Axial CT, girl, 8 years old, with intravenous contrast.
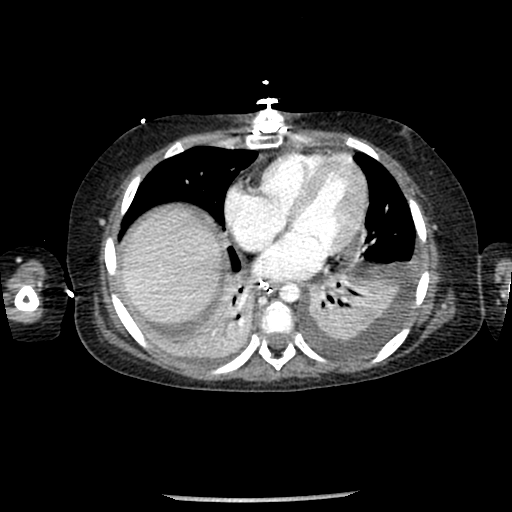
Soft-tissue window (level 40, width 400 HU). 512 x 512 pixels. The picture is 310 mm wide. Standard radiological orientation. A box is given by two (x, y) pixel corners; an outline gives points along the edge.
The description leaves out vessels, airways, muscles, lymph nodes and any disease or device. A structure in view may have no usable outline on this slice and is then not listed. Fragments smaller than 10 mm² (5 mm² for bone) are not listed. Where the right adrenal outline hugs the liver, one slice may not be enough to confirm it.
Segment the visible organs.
The liver is at outline (165, 208) (184, 210) (205, 223) (215, 236) (220, 253) (220, 280) (213, 299) (200, 315) (180, 324) (159, 323) (142, 315) (129, 299) (121, 277) (122, 254) (129, 234) (144, 218). The right lung is at outline (197, 146) (251, 150) (256, 153) (252, 162) (241, 169) (229, 184) (223, 198) (222, 221) (218, 221) (195, 203) (177, 199) (152, 205) (124, 226) (124, 217) (147, 175) (164, 160); (230, 250)-(238, 268). Heart: outline (318, 147) (344, 150) (359, 166) (368, 188) (367, 212) (361, 231) (332, 263) (305, 281) (283, 283) (266, 275) (250, 274) (228, 234) (224, 209) (227, 191) (245, 171) (271, 155). Esophagus at (253, 279)-(276, 295). The vertebral canal is at (267, 333)-(289, 349). Left lung at outline (357, 153) (365, 154) (380, 163) (395, 180) (405, 198) (415, 231) (413, 250) (408, 259) (377, 262) (365, 257) (373, 241) (368, 241) (365, 225) (369, 205) (368, 182) (354, 158). The bone is at (14, 285)-(39, 311); (104, 239)-(116, 274); outline (113, 295) (122, 303) (138, 327) (145, 342) (144, 346) (132, 336) (122, 323) (112, 301); outline (138, 176) (139, 181) (133, 197) (126, 210) (122, 213) (121, 204) (124, 194) (130, 183); (165, 142)-(183, 157); outline (254, 334) (257, 336) (259, 344) (241, 365) (231, 371) (221, 373) (214, 372) (235, 359) (249, 345); (246, 135)-(282, 148); outline (263, 340) (265, 340) (266, 346) (270, 353) (270, 357) (273, 359) (281, 358) (290, 343) (293, 346) (295, 352) (278, 370) (268, 362) (259, 352); (262, 301)-(291, 332); outline (298, 334) (301, 335) (303, 341) (312, 351) (323, 360) (322, 361) (310, 357) (296, 344) (295, 337); (346, 138)-(377, 158); outline (405, 329) (408, 331) (403, 341) (388, 356) (379, 361) (374, 361) (382, 348) (391, 339); outline (410, 200) (412, 200) (418, 207) (424, 222) (426, 230) (424, 240) (421, 239) (416, 229) (410, 207); (416, 272)-(428, 304). Body surface (skin) at outline (266, 103) (294, 112) (346, 110) (374, 114) (399, 122) (417, 134) (459, 182) (471, 207) (479, 237) (486, 243) (510, 242) (510, 299) (499, 325) (478, 333) (445, 357) (384, 377) (333, 387) (257, 393) (185, 389) (124, 375) (95, 358) (70, 323) (53, 337) (41, 341) (26, 341) (16, 336) (1, 299) (1, 254) (25, 246) (60, 254) (66, 246) (76, 192) (93, 164) (118, 138) (138, 124) (155, 118) (177, 114) (237, 114).